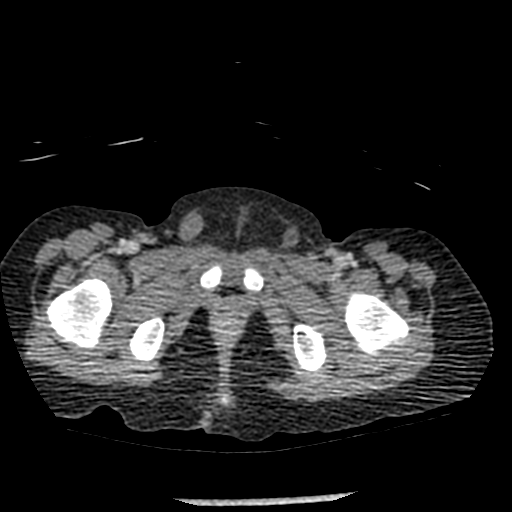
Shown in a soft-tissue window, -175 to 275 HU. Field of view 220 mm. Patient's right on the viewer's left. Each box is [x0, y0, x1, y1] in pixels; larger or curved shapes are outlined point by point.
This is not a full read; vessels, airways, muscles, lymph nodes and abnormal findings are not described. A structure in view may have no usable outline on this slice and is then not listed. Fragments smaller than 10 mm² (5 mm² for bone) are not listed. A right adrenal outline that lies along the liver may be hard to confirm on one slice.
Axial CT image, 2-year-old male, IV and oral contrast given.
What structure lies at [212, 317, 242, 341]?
Rectum.
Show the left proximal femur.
Outline 356,292 365,292 375,296 398,314 408,326 407,335 401,341 386,345 365,358 362,357 344,320 348,297 351,293; about 5.2 cm² on this slice.
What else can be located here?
- Right proximal femur: outline 89,279 100,280 107,285 112,306 96,343 90,347 83,347 57,330 49,315 49,305 59,294; about 5.7 cm² on this slice
- Other bones: [130, 318, 163, 360]; [200, 266, 221, 288]; [244, 268, 263, 290]; [293, 324, 326, 371]
- Outer skin contour: outline 216,187 254,188 277,195 307,210 329,233 337,236 369,228 404,227 426,232 439,240 478,289 491,319 491,350 473,388 458,401 424,413 343,431 285,434 259,441 241,441 195,431 139,431 104,410 79,417 57,412 32,379 1,303 4,299 1,255 30,223 57,208 90,206 154,220 185,196